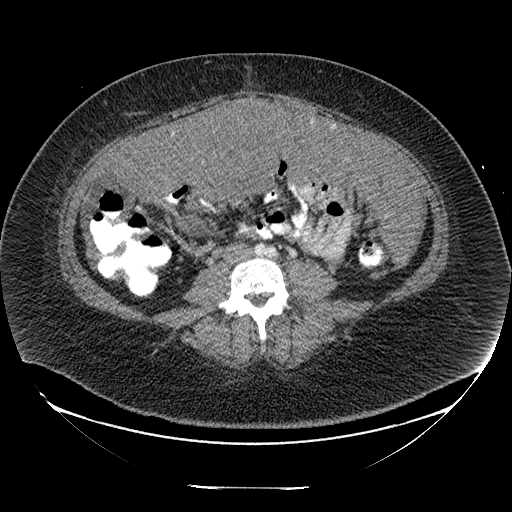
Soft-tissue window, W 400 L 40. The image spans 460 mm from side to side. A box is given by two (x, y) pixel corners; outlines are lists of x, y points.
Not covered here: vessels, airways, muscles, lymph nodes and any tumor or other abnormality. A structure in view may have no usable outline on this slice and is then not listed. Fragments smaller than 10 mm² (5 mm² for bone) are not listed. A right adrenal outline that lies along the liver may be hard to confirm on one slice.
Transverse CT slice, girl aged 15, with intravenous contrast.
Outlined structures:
Large intestine: outline (115, 185) (133, 195) (135, 206) (150, 215) (156, 232) (173, 249) (168, 264) (159, 272) (156, 289) (146, 296) (131, 293) (119, 279) (109, 280) (97, 268) (89, 218) (98, 204) (100, 192); outline (369, 232) (376, 232) (379, 235) (385, 246) (387, 254) (384, 263) (373, 268) (365, 267) (359, 262) (360, 246) (365, 236)
Small intestine: outline (185, 182) (190, 187) (189, 192) (181, 199) (177, 205) (172, 205) (165, 199) (166, 194) (169, 191) (179, 187); outline (200, 197) (205, 198) (213, 203) (216, 206) (217, 211) (213, 212) (205, 208) (198, 201); outline (281, 157) (288, 161) (288, 179) (291, 182) (297, 184) (309, 179) (327, 182) (362, 213) (362, 218) (352, 230) (342, 266) (309, 257) (300, 245) (292, 246) (285, 237) (268, 240) (234, 235) (234, 228) (244, 215) (257, 218) (272, 207) (290, 211) (299, 207) (285, 183) (276, 177); outline (275, 185) (278, 186) (281, 190) (280, 197) (273, 201) (265, 203) (263, 200) (264, 194)
Skeleton: outline (257, 258) (269, 260) (280, 269) (288, 294) (282, 312) (279, 314) (273, 313) (266, 319) (264, 324) (266, 336) (263, 339) (260, 337) (256, 321) (249, 313) (239, 315) (237, 310) (227, 312) (223, 306) (219, 305) (230, 296) (230, 277) (234, 269) (243, 262) with a hole (252, 291) (257, 293) (273, 291) (275, 294) (262, 307) (257, 308) (243, 297) (246, 293)
Outer skin contour: outline (225, 52) (302, 54) (352, 66) (393, 84) (413, 97) (454, 137) (485, 188) (511, 260) (511, 287) (500, 332) (491, 357) (477, 377) (386, 413) (339, 425) (286, 430) (218, 429) (179, 425) (133, 413) (23, 359) (2, 296) (0, 239) (3, 218) (28, 165) (55, 128) (83, 101) (111, 82) (161, 62)